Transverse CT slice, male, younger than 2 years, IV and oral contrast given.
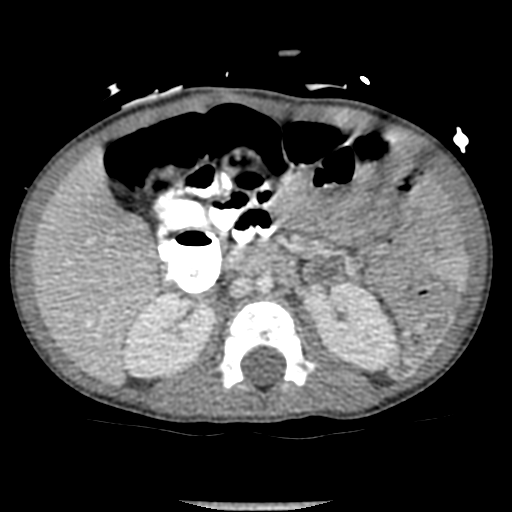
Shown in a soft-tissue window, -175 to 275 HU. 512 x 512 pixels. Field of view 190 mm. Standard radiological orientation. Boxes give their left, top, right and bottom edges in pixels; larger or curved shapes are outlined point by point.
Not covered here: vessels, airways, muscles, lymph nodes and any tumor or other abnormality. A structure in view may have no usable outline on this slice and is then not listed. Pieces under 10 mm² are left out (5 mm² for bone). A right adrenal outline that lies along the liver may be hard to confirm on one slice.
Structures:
Spinal canal: left=241, top=345, right=285, bottom=384
Liver: outline (95, 145) (98, 146) (105, 194) (115, 209) (148, 238) (156, 281) (156, 293) (136, 312) (123, 336) (119, 360) (125, 379) (117, 384) (106, 384) (94, 378) (58, 345) (40, 314) (32, 273) (32, 244) (40, 215) (62, 177)
Spleen: left=432, top=249, right=467, bottom=289
Small intestine: outline (290, 119) (334, 122) (383, 132) (406, 146) (434, 174) (453, 201) (464, 234) (461, 247) (440, 252) (429, 264) (435, 276) (461, 294) (455, 311) (448, 307) (432, 307) (406, 325) (399, 326) (381, 300) (353, 279) (307, 282) (303, 270) (309, 260) (348, 261) (352, 254) (340, 245) (285, 229) (276, 231) (272, 242) (286, 260) (286, 265) (266, 261) (249, 269) (234, 269) (199, 293) (185, 293) (164, 282) (147, 202) (155, 178) (160, 173) (186, 171) (218, 161) (242, 148) (248, 150) (269, 175) (281, 179) (291, 170) (283, 133) (283, 123)
Large intestine: outline (226, 100) (244, 102) (280, 120) (281, 144) (289, 164) (282, 175) (274, 175) (244, 146) (193, 167) (156, 170) (148, 188) (141, 194) (120, 191) (105, 175) (100, 156) (103, 147) (112, 139) (167, 116) (190, 110) (204, 111); outline (438, 312) (448, 312) (455, 317) (445, 335) (408, 378) (397, 381) (390, 379) (386, 374) (386, 370) (400, 363) (402, 334) (404, 331) (420, 317) (429, 313)
Right kidney: outline (165, 293) (181, 294) (210, 306) (215, 314) (211, 335) (196, 360) (183, 371) (151, 378) (132, 375) (125, 369) (123, 361) (128, 332) (144, 307)
Left kidney: outline (341, 282) (350, 282) (375, 298) (393, 326) (398, 350) (397, 363) (368, 370) (340, 359) (327, 350) (306, 311) (302, 292) (308, 286) (319, 285) (329, 295) (331, 286)
Bones: outline (260, 301) (274, 302) (290, 315) (294, 332) (300, 340) (302, 358) (313, 365) (306, 373) (303, 384) (297, 385) (291, 380) (286, 380) (284, 376) (287, 364) (284, 355) (277, 348) (260, 343) (248, 350) (240, 360) (243, 378) (228, 388) (224, 386) (224, 374) (220, 365) (225, 355) (226, 339) (231, 335) (230, 325) (236, 314) (246, 305)
Skin surface: outline (186, 87) (273, 91) (356, 100) (415, 124) (443, 142) (456, 155) (485, 209) (491, 236) (492, 274) (479, 325) (464, 351) (444, 374) (405, 401) (359, 419) (171, 423) (95, 401) (69, 386) (44, 363) (22, 327) (10, 284) (12, 231) (27, 190) (51, 157) (89, 127) (132, 100)